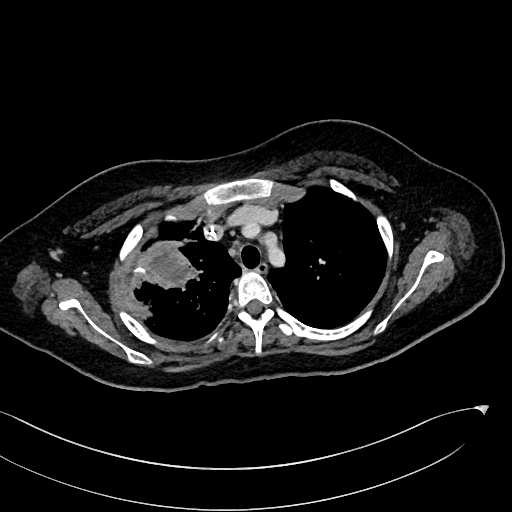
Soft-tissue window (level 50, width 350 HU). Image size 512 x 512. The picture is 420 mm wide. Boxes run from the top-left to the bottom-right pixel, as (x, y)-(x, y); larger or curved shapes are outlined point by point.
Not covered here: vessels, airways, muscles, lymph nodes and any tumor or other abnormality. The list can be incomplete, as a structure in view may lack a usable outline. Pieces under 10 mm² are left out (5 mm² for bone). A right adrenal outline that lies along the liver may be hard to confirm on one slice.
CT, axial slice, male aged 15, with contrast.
Anatomy:
Spinal canal: (246, 299)-(262, 315)
Right lung: outline (163, 221) (193, 221) (201, 226) (207, 240) (222, 243) (236, 260) (245, 246) (253, 246) (259, 253) (258, 264) (252, 268) (243, 265) (240, 275) (233, 280) (223, 318) (212, 331) (197, 339) (176, 340) (152, 331) (147, 323) (151, 314) (149, 307) (135, 294) (145, 282) (165, 289) (183, 289) (199, 273) (180, 250) (180, 241) (157, 238) (158, 226); 49.4 cm²
Left lung: outline (317, 186) (328, 188) (362, 206) (375, 221) (385, 247) (385, 269) (375, 292) (348, 321) (332, 327) (315, 327) (295, 317) (286, 309) (268, 280) (273, 270) (286, 266) (284, 209) (288, 204) (299, 202) with a hole (319, 257) (326, 263) (318, 267) (317, 259); 78.9 cm²
Esophagus: (256, 263)-(268, 274)
Bones: outline (69, 299) (77, 300) (83, 312) (87, 314) (87, 317) (108, 336) (117, 340) (122, 345) (131, 350) (143, 354) (152, 362) (148, 365) (131, 361) (128, 358) (128, 355) (125, 350) (118, 343) (94, 328) (78, 308) (69, 307) (63, 310) (59, 306) (60, 302); outline (137, 226) (141, 227) (141, 237) (122, 259) (120, 257) (122, 247) (129, 234); outline (122, 312) (133, 318) (154, 340) (154, 342) (151, 343) (144, 341) (136, 336) (124, 323) (120, 315); (205, 179)-(271, 203); (238, 272)-(271, 305); outline (267, 309) (270, 309) (273, 312) (273, 315) (263, 326) (261, 335) (261, 348) (259, 351) (257, 351) (256, 337) (252, 328) (239, 318) (238, 314) (241, 312) (245, 312) (253, 320) (258, 321) (262, 318) (262, 314); outline (278, 310) (287, 313) (306, 326) (319, 330) (337, 330) (347, 326) (367, 312) (369, 312) (369, 316) (361, 325) (347, 335) (335, 339) (324, 340) (300, 336) (293, 331) (289, 334) (285, 333) (280, 327) (280, 325) (290, 325) (280, 316); outline (331, 180) (334, 180) (350, 191) (353, 194) (354, 198) (333, 189) (330, 183); outline (431, 250) (442, 254) (443, 259) (440, 261) (429, 263) (424, 268) (415, 288) (401, 302) (387, 319) (384, 328) (374, 333) (377, 326) (389, 315) (416, 282) (420, 274) (420, 270) (423, 265) (426, 254); outline (380, 217) (384, 218) (387, 221) (391, 230) (393, 242) (391, 255) (388, 251) (378, 227) (377, 221)
Skin surface: outline (327, 119) (352, 120) (377, 128) (427, 160) (468, 179) (486, 194) (499, 221) (505, 263) (495, 290) (478, 308) (405, 351) (348, 373) (277, 377) (203, 385) (179, 391) (136, 391) (107, 385) (0, 330) (1, 236) (76, 185) (108, 168) (137, 160) (200, 160) (232, 154) (295, 126)